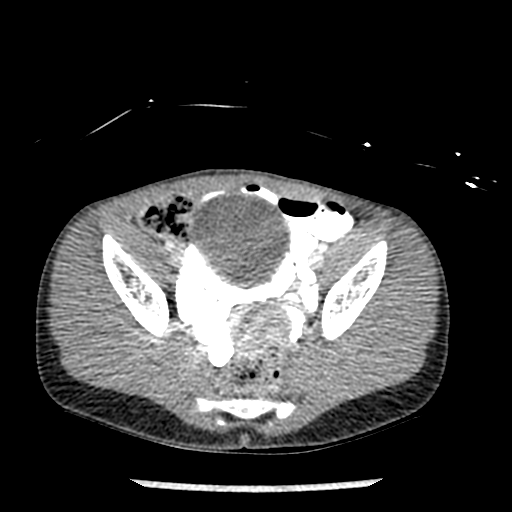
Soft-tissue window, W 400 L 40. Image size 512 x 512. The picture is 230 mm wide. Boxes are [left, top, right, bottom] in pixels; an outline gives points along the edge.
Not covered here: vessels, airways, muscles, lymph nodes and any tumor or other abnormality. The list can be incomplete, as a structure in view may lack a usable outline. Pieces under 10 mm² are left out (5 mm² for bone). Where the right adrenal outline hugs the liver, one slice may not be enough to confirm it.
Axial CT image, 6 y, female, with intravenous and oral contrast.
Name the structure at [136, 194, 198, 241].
Large intestine.
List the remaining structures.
- Small intestine: outline 244,184 265,186 296,201 342,202 352,210 355,226 349,234 312,254 310,269 318,282 318,306 298,338 288,336 287,316 278,304 259,301 246,305 231,313 234,356 223,365 214,365 176,310 175,283 184,247 191,240 207,271 217,280 239,289 254,289 270,281 283,267 288,253 288,225 279,210 267,200 251,193 215,196 202,202 195,199 198,192 212,186
- Urinary bladder: outline 226,195 263,198 278,210 289,231 288,248 279,269 272,279 260,286 234,287 227,284 210,270 196,248 193,230 197,215 207,202
- Rectum: outline 258,347 273,347 280,352 282,356 282,382 279,388 269,392 225,393 221,391 217,385 217,377 222,368 238,351
- Skeleton: outline 106,234 120,244 128,258 139,266 164,293 168,309 168,323 161,336 154,335 132,315 109,280 103,264 103,239; outline 198,398 215,402 223,400 229,401 232,399 261,399 275,404 283,402 290,403 295,407 290,414 282,418 278,417 277,409 275,407 272,407 254,417 245,418 218,407 212,407 207,411 200,411 199,404 197,402; outline 380,241 386,243 387,249 383,275 376,290 351,325 334,339 328,339 323,335 321,326 321,313 328,292 348,272 349,268 353,267 372,246
- Outer skin contour: outline 216,168 276,174 358,196 395,208 419,226 439,258 450,313 445,368 437,388 423,406 369,435 338,445 213,453 181,449 128,435 74,415 54,401 38,371 35,316 42,270 62,229 80,210 103,198 181,174